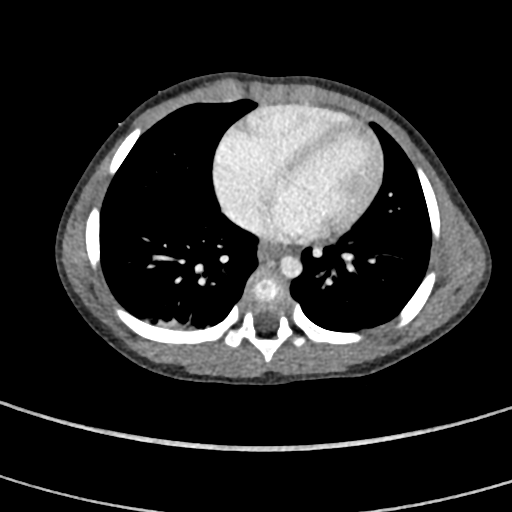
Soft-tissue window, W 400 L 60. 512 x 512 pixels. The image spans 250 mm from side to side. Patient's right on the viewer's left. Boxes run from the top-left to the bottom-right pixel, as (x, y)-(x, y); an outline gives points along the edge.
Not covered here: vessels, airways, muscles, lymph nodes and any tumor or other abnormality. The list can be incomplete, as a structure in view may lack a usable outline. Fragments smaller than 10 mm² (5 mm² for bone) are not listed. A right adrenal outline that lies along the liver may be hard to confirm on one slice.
Pediatric CT, axial slice, 4-year-old boy, contrast given.
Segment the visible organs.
[{"structure": "right lung", "location": ["outline (240, 100) (253, 103) (253, 107) (230, 123) (221, 134) (211, 156) (209, 183) (217, 212) (254, 240) (255, 265) (245, 279) (241, 294) (219, 321) (211, 313) (206, 323) (198, 324) (193, 320) (193, 308) (184, 320) (173, 313) (168, 317) (137, 315) (118, 300) (102, 266) (100, 217) (108, 189) (134, 145) (161, 120) (194, 104) (231, 104) with a hole (144, 249) (149, 253) (184, 257) (188, 262) (184, 266) (163, 262) (130, 282) (129, 279) (139, 273) (149, 260) with a hole (220, 253) (230, 256) (226, 265) (228, 275) (222, 277) (222, 294) (217, 294) (215, 286) (208, 295) (195, 283) (193, 264) (203, 262) (210, 278) (218, 283) (221, 266) (217, 257) with a hole (182, 272) (185, 278) (175, 286) (173, 279)"]},
{"structure": "heart", "location": ["outline (267, 105) (309, 105) (333, 110) (359, 120) (377, 139) (382, 156) (379, 185) (364, 210) (341, 233) (307, 244) (277, 243) (262, 239) (222, 211) (213, 178) (218, 145) (236, 122)"]},
{"structure": "spinal canal", "location": ["outline (264, 310) (272, 311) (279, 321) (279, 326) (274, 331) (260, 332) (256, 330) (253, 326) (253, 321) (256, 315)"]},
{"structure": "esophagus", "location": ["(259, 244)-(280, 262)"]},
{"structure": "left lung", "location": ["outline (376, 128) (380, 128) (401, 149) (419, 181) (429, 221) (427, 264) (411, 296) (386, 321) (374, 325) (365, 322) (349, 330) (328, 329) (315, 323) (304, 312) (292, 294) (291, 286) (304, 273) (304, 251) (309, 251) (313, 260) (319, 260) (327, 248) (335, 248) (350, 234) (374, 205) (384, 182) (385, 167) (384, 148) with a hole (344, 249) (358, 255) (365, 251) (388, 251) (402, 255) (409, 262) (381, 256) (372, 266) (361, 257) (357, 265) (360, 277) (352, 274) (350, 279) (345, 271) (339, 269) (341, 262) (337, 254) with a hole (331, 265) (339, 267) (340, 279) (322, 292) (313, 275)"]},
{"structure": "bones", "location": ["outline (94, 209) (98, 213) (99, 255) (98, 259) (93, 265) (88, 257) (86, 249) (85, 232) (87, 220)", "outline (136, 129) (139, 130) (137, 138) (119, 166) (113, 172) (111, 172) (110, 164) (116, 151) (122, 142)", "outline (235, 306) (238, 310) (236, 320) (216, 339) (198, 343) (176, 344) (159, 342) (146, 338) (128, 326) (117, 313) (118, 310) (121, 310) (152, 326) (179, 331) (194, 331) (204, 330) (222, 322)", "outline (247, 313) (250, 313) (252, 317) (253, 328) (255, 333) (254, 337) (259, 340) (276, 340) (278, 338) (277, 332) (280, 326) (280, 319) (284, 317) (287, 320) (288, 327) (291, 330) (291, 334) (278, 346) (268, 361) (266, 361) (262, 352) (245, 336) (242, 337) (240, 342) (234, 347) (227, 344) (225, 341) (226, 337) (231, 331) (236, 332) (242, 327) (244, 318)", "(255, 280)-(277, 299)", "outline (297, 304) (302, 313) (312, 323) (320, 328) (333, 332) (356, 334) (359, 336) (359, 339) (357, 341) (337, 344) (315, 341) (311, 339) (294, 320) (293, 314)", "outline (431, 273) (433, 273) (434, 275) (434, 281) (427, 299) (420, 310) (407, 323) (400, 325) (402, 320) (401, 313) (403, 309) (426, 277)", "outline (419, 169) (427, 178) (434, 193) (438, 207) (440, 223) (439, 233) (437, 236) (433, 231) (430, 221) (428, 207) (418, 173)"]},
{"structure": "skin surface", "location": ["outline (222, 72) (302, 75) (334, 80) (379, 99) (424, 138) (474, 216) (490, 253) (487, 285) (477, 303) (459, 323) (422, 349) (375, 373) (274, 386) (171, 379) (134, 363) (96, 333) (66, 293) (56, 265) (56, 236) (66, 204) (96, 152) (137, 107) (175, 84)"]}]